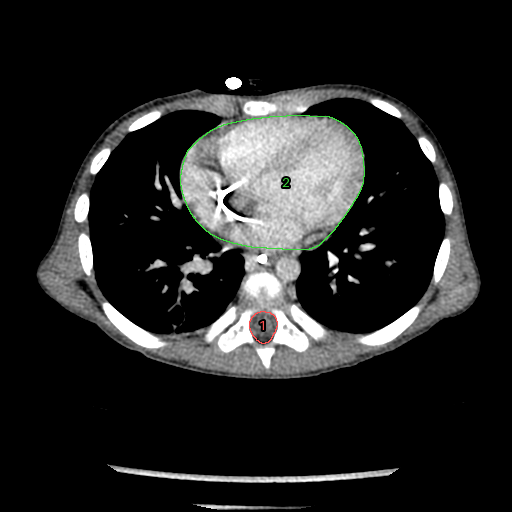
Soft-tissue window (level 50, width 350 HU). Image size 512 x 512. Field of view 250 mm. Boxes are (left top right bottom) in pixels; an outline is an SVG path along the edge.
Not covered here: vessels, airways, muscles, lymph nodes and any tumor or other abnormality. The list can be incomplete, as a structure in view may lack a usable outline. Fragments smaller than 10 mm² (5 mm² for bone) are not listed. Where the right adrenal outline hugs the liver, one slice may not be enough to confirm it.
Transverse CT slice, 6 y, boy, with intravenous and oral contrast.
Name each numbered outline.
1: spinal canal
2: heart
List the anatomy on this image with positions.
- Right lung: outline M182 110L213 114L219 121L197 136L185 150L177 170V188L166 173L161 175V164L156 158L153 187L158 192L165 187L171 205L181 212L185 209L218 248L204 255L198 251L190 259L175 265L181 277L175 300L165 313L167 315L178 306L182 310V319L172 323L169 331L159 332L135 323L118 310L100 288L90 237V194L96 176L130 133Z with a hole M156 257L167 261L168 266L145 273L143 268Z; outline M226 252L238 254L243 259V274L235 293L224 309L210 323L195 329L184 330L182 326L187 315L182 305V296L199 292L200 290L194 284L192 278L194 279L198 275L210 276L214 269V261Z
- Heart: outline M286 115L329 116L355 134L361 146L364 176L352 205L335 229L319 245L309 249L251 247L210 234L192 216L182 194L180 174L187 150L207 132L223 124Z
- Spinal canal: outline M260 311L270 312L275 316L277 321L275 332L271 339L265 343H261L256 340L249 328V321L251 317L255 313Z
- Esophagus: (255 250 271 267)
- Left lung: outline M341 98L370 104L404 125L431 164L437 180L439 209L443 215V235L425 290L398 317L369 331H344L322 323L304 308L296 289L302 272L301 256L317 250L334 235L366 181V154L354 130L333 115L310 111L313 106Z with a hole M370 225H374L376 231L361 238L358 230Z with a hole M363 241H374L377 246L365 252L360 262L350 254Z with a hole M327 249H332L340 258L342 274L337 279L340 298L331 294L327 284Z with a hole M390 257L400 263L388 271L382 262Z with a hole M352 272L360 280L359 284L345 278Z
- Skeleton: (74 195 88 221); outline M82 234L88 238L91 247L92 263L89 269V273H86L82 267V263L79 256L78 241Z; (90 149 109 173); outline M105 304H109L130 322L160 342L161 345L158 347L150 348L136 343L112 323L104 310Z; (129 112 159 130); (208 308 235 340); outline M248 311L251 312L249 315L248 323V329L252 337L251 341L242 342L229 351H223L218 344L220 337L239 321L242 314Z; (244 102 275 115); (247 273 278 293); (257 348 274 367); outline M276 311L282 312L286 318L300 332L305 335L308 341V345L304 350L298 351L285 343L274 341V336L278 328L277 318L275 314Z; outline M293 305L316 323L321 333L317 338L310 335L294 319L291 313V307Z; outline M413 308H416L418 310L415 318L404 330L394 338L382 344L369 345L364 343L363 339L381 330Z; (373 100 400 116); (419 138 435 160); (434 240 450 281); (439 184 452 213)
- Outer skin contour: outline M306 86H355L379 92L406 106L431 131L457 187L479 274L477 294L466 309L390 351L342 369L295 379H242L182 369L129 349L57 303L43 289L38 270L58 228L70 189L96 141L119 118L153 100L186 92L212 90L234 97L256 91L269 93Z